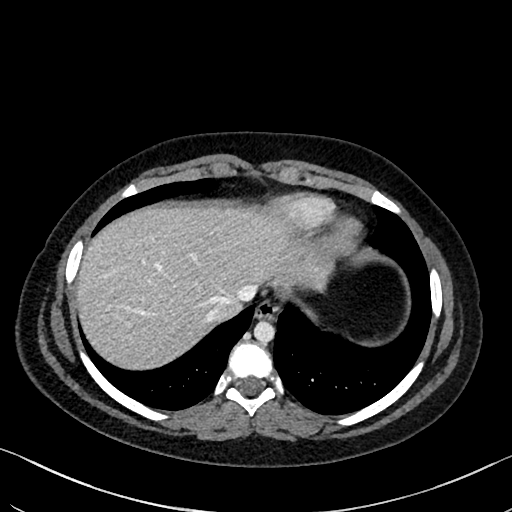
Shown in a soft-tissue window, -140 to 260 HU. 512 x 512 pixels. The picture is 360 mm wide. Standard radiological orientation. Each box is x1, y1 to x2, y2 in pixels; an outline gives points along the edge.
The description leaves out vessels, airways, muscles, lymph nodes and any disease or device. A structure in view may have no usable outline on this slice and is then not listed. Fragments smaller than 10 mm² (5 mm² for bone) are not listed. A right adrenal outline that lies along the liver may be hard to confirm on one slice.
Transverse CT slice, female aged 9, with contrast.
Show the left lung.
Outline [376, 207, 394, 214, 409, 229, 423, 257, 431, 307, 425, 340, 409, 370, 384, 395, 352, 411, 321, 413, 305, 405, 284, 384, 276, 368, 274, 341, 278, 317, 288, 307, 294, 308, 318, 332, 368, 350, 389, 346, 404, 333, 412, 315, 412, 285, 406, 270, 391, 255, 371, 243, 378, 227].
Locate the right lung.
Outline [248, 308, 253, 311, 249, 326, 229, 350, 225, 366, 213, 388, 196, 403, 180, 409, 153, 407, 131, 397, 105, 377, 88, 352, 89, 347, 104, 362, 120, 370, 157, 370, 181, 358, 215, 328]; outline [197, 180, 211, 181, 212, 185, 200, 191, 178, 193, 170, 197, 158, 199, 151, 203, 146, 203, 140, 207, 134, 207, 114, 217, 104, 225, 99, 227, 100, 221, 119, 202, 131, 196, 141, 194, 147, 190, 157, 188, 165, 184, 173, 184, 175, 182, 195, 182].
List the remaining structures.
- Liver: outline [148, 208, 254, 209, 293, 239, 330, 256, 336, 269, 322, 292, 300, 286, 242, 285, 214, 324, 181, 354, 152, 367, 123, 367, 104, 357, 88, 339, 80, 317, 77, 287, 86, 254, 98, 234, 116, 219]
- Spinal canal: x1=239 y1=377 x2=262 y2=395
- Esophagus: x1=255 y1=301 x2=275 y2=320
- Heart: outline [301, 191, 318, 192, 328, 196, 341, 210, 365, 226, 367, 232, 364, 239, 348, 257, 337, 257, 300, 241, 265, 217, 266, 200]
- Spleen: x1=360 y1=341 x2=368 y2=345
- Bones: x1=66 y1=242 x2=82 y2=282; outline [81, 353, 83, 353, 89, 359, 102, 376, 117, 390, 148, 409, 159, 414, 162, 414, 166, 417, 162, 419, 151, 419, 130, 409, 114, 399, 92, 377, 82, 360]; x1=123 y1=185 x2=136 y2=196; x1=216 y1=376 x2=230 y2=393; outline [230, 388, 234, 388, 242, 397, 247, 400, 257, 398, 267, 388, 272, 389, 274, 396, 266, 400, 255, 410, 252, 415, 250, 415, 249, 412, 243, 406, 235, 400, 232, 400, 226, 396]; x1=230 y1=344 x2=271 y2=377; x1=276 y1=378 x2=282 y2=392; outline [420, 363, 422, 364, 422, 366, 415, 379, 409, 387, 392, 403, 377, 413, 355, 423, 342, 424, 339, 422, 345, 418, 354, 415, 384, 397, 394, 389]; outline [376, 191, 392, 202, 399, 210, 396, 212, 374, 203, 371, 199, 374, 192]; x1=430 y1=270 x2=442 y2=315
- Skin surface: outline [210, 132, 309, 134, 360, 145, 400, 168, 446, 215, 461, 237, 475, 269, 483, 333, 477, 361, 465, 387, 433, 423, 399, 443, 340, 461, 292, 467, 232, 467, 168, 457, 108, 437, 60, 409, 36, 387, 18, 354, 15, 320, 28, 271, 53, 228, 93, 182, 120, 162, 164, 140]